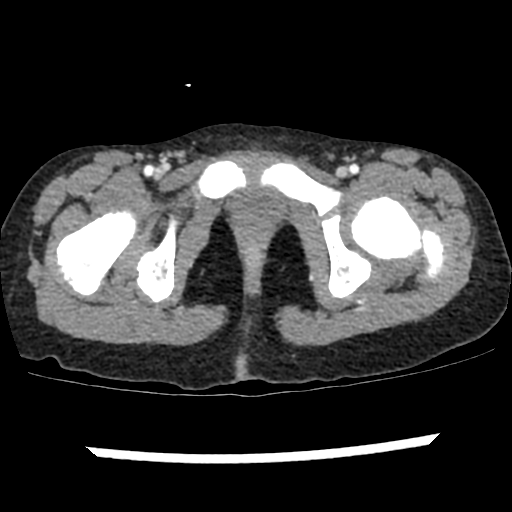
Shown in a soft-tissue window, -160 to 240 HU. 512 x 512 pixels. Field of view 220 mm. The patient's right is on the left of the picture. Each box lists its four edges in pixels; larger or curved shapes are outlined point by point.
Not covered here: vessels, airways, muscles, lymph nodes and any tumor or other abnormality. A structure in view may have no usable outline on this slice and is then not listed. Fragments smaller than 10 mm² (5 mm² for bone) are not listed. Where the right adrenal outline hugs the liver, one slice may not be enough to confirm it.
Axial CT, 3-year-old girl, IV contrast given.
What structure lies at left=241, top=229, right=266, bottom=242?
Uterus with cervix.
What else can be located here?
Upper right femur: outline (120, 211) (130, 211) (133, 214) (135, 231) (103, 274) (97, 288) (90, 293) (81, 293) (64, 278) (57, 257) (57, 248) (66, 236) (106, 214)
Bladder: left=230, top=186, right=286, bottom=228
Rectum: left=243, top=244, right=261, bottom=272
Upper left femur: outline (380, 197) (392, 199) (404, 208) (419, 231) (420, 241) (422, 232) (425, 230) (438, 236) (442, 246) (442, 264) (433, 277) (428, 274) (429, 263) (422, 245) (414, 247) (405, 256) (380, 258) (367, 251) (355, 240) (352, 233) (354, 218) (365, 202)
Remaining bones: left=137, top=222, right=175, bottom=301; left=198, top=161, right=245, bottom=198; outline (278, 163) (291, 164) (319, 184) (338, 192) (340, 195) (337, 204) (324, 214) (319, 215) (317, 208) (311, 202) (305, 202) (290, 197) (274, 185) (263, 184) (261, 182) (261, 177) (264, 171); outline (335, 215) (340, 217) (338, 230) (345, 247) (367, 260) (370, 264) (370, 274) (368, 278) (350, 294) (343, 297) (334, 296) (328, 287) (331, 264) (322, 226) (324, 220)
Body surface (skin): outline (223, 123) (283, 126) (343, 138) (397, 143) (433, 152) (458, 165) (485, 194) (510, 248) (510, 302) (500, 318) (478, 339) (415, 367) (376, 376) (292, 385) (244, 383) (190, 390) (125, 383) (76, 373) (25, 354) (14, 337) (1, 304) (4, 298) (0, 240) (1, 219) (30, 177) (55, 156) (75, 148) (160, 141)